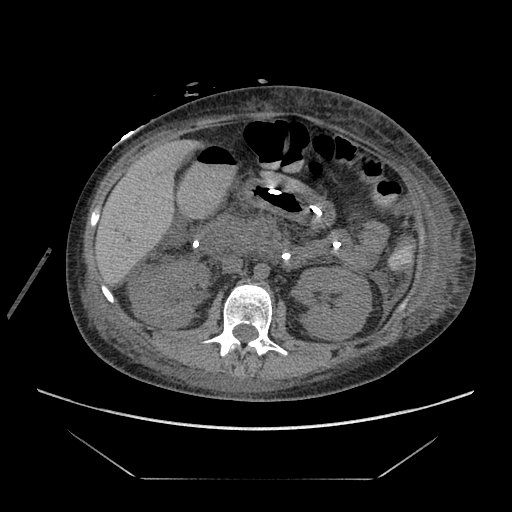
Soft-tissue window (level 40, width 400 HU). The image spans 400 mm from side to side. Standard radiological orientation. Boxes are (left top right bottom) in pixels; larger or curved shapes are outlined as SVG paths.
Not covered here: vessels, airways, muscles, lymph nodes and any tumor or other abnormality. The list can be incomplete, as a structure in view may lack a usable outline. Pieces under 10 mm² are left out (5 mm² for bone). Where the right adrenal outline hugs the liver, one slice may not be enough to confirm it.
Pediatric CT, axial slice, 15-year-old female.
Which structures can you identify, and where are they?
- Liver: outline M185 140H196L202 146L192 149L174 173L170 223L157 243L112 287L100 273L95 245L106 202L136 161L165 144Z; outline M261 171H269L283 175L305 185L307 188L302 191L298 190L283 181L272 179L262 175L260 173Z
- Right kidney: outline M176 258H189L201 262L207 266L211 274L205 298L194 308L193 320L183 327L174 329L156 327L139 320L131 308L127 292L128 281L136 271L145 266Z
- Large intestine: outline M208 145L227 148L237 158L238 168L222 207L207 217L195 219L188 217L178 208L175 198L176 190L189 164Z; outline M278 117L306 122L333 136V157L322 179L306 172L288 173L263 169L259 166L242 138L240 132L242 124L250 118Z; (371 176 403 208); (387 234 416 273)
- Duodenum: outline M225 210L233 211L210 234L209 238L214 245L227 251L258 254L277 246H300L311 240L322 239L338 229L345 230L350 235L351 248L348 254L338 262L313 263L293 269H285L266 261H255L238 256L224 257L216 261L193 247L190 239L198 228Z
- Pancreas: (212 216 279 251)
- Spinal canal: (233 323 257 340)
- Stomach: outline M249 178L271 180L301 194L312 192L322 196L333 204L335 219L329 226L316 229L251 205L243 198V188Z
- Left kidney: outline M315 266L344 268L369 283L371 310L363 327L345 339L330 341L314 337L300 322L299 314L305 312L308 307L290 291L301 274Z
- Small intestine: outline M336 134L350 140L380 159L385 168L384 173L367 185H364L361 182L360 173L355 168L340 163L334 159L336 153Z; outline M368 220L380 222L386 225L390 231L377 263L372 269L363 273L348 269L343 266L342 263L350 255L352 247L358 238L361 227Z
- Bones: (92 214 97 223); (102 288 113 300); outline M244 285L257 286L268 294L271 303V318L267 329V337L273 345L278 346L284 353L272 348L263 353H258L249 343L259 333L257 328L247 320L241 321L233 327L232 334L238 342L225 354L221 353V344L211 340L224 329V307L227 299L237 287Z
- Skin surface: outline M265 83L327 90L363 102L393 120L422 147L453 190L469 224L475 250V270L467 299L456 317L436 338L389 373L331 395L297 401H234L178 393L135 379L108 364L90 348L72 314L66 285V245L78 199L100 162L129 132L190 98Z